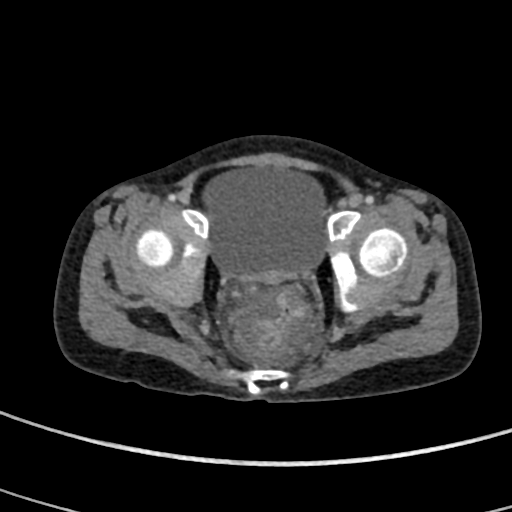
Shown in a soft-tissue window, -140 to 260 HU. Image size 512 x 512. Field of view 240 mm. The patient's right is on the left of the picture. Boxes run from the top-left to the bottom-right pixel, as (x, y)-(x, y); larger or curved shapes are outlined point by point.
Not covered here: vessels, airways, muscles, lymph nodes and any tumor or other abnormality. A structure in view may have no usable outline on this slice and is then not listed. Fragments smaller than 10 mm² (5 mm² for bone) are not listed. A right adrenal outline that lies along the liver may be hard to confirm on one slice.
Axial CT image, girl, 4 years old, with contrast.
Anatomy:
Right femoral head: outline (152, 230) (164, 234) (169, 240) (172, 247) (171, 257) (168, 262) (161, 267) (156, 267) (148, 263) (143, 259) (138, 251) (138, 243) (141, 237) (145, 233); 2.2 cm²
Urinary bladder: outline (244, 166) (290, 168) (311, 176) (320, 184) (324, 197) (324, 245) (321, 257) (315, 263) (300, 268) (238, 272) (222, 267) (214, 260) (204, 188) (216, 176); 24.8 cm²
Rectum: outline (285, 284) (301, 285) (308, 296) (313, 320) (311, 339) (304, 351) (290, 361) (258, 364) (235, 348) (231, 331) (232, 315) (241, 306) (269, 289); 11.5 cm²
Uterus and cervix: outline (287, 271) (295, 271) (298, 274) (296, 276) (285, 278) (277, 282) (264, 282) (259, 280) (242, 281) (239, 278) (239, 276) (243, 274); 1.1 cm²
Left femoral head: outline (381, 228) (394, 230) (401, 235) (406, 245) (406, 254) (403, 263) (399, 268) (387, 275) (377, 276) (364, 270) (360, 260) (360, 253) (368, 236) (374, 230); 3.9 cm²
Other bones: (182, 210)-(207, 238); (247, 370)-(286, 393); outline (344, 211) (356, 212) (359, 214) (359, 218) (353, 225) (351, 230) (342, 239) (335, 239) (332, 241) (330, 239) (328, 230) (328, 220) (332, 215); outline (339, 252) (347, 254) (351, 261) (356, 276) (355, 283) (349, 287) (344, 294) (345, 300) (348, 303) (355, 306) (355, 309) (352, 310) (346, 310) (342, 304) (341, 289) (332, 262) (332, 258)
Skin surface: outline (260, 134) (294, 136) (335, 148) (381, 172) (423, 188) (455, 213) (471, 246) (482, 320) (479, 345) (463, 371) (443, 382) (410, 391) (281, 405) (156, 391) (92, 374) (65, 356) (54, 330) (54, 293) (66, 241) (84, 208) (119, 182) (211, 144)